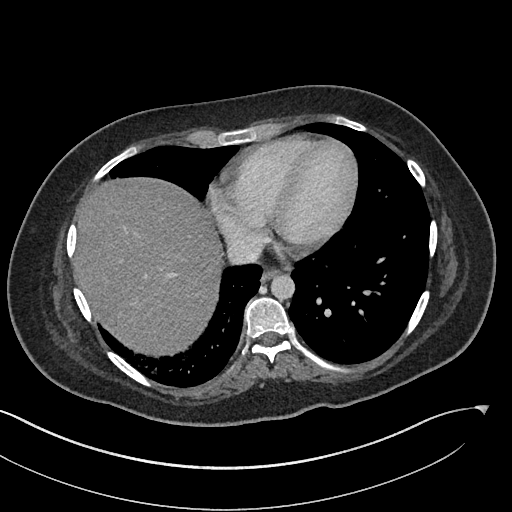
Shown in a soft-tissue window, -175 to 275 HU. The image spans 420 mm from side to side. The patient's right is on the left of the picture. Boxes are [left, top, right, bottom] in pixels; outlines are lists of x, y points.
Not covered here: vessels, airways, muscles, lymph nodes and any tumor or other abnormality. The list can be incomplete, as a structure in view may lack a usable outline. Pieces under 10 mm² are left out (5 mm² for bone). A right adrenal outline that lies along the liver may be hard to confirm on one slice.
Transverse CT slice, 15-year-old boy, with contrast.
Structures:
[{"structure": "liver", "location": ["outline 126,177 157,178 185,190 206,209 221,241 220,286 211,316 188,347 166,357 138,353 111,335 96,317 76,277 77,224 82,202 99,183"]},
{"structure": "right lung", "location": ["outline 245,264 259,267 259,288 244,308 235,351 225,367 211,379 191,387 159,383 113,351 102,337 101,329 135,353 146,356 172,356 183,352 203,332 213,314 223,270 228,266", "outline 160,145 199,148 236,146 238,150 209,184 204,197 200,200 178,185 156,177 113,178 110,176 110,171 118,163"]},
{"structure": "heart", "location": ["outline 300,132 331,137 353,152 357,181 347,217 339,229 314,250 299,251 271,243 255,261 230,264 226,240 206,202 213,179 245,148"]},
{"structure": "spinal canal", "location": ["[259, 331, 278, 345]"]},
{"structure": "esophagus", "location": ["[261, 269, 277, 281]"]},
{"structure": "left lung", "location": ["outline 319,122 364,132 399,157 419,185 429,213 427,276 423,290 399,336 378,355 358,363 339,363 318,354 298,332 288,312 296,291 291,275 296,264 310,256 314,260 314,254 343,230 358,193 360,169 354,152 343,141 306,128 with a hole 383,255 386,258 376,264 375,261 with a hole 363,289 377,289 382,294 365,296 361,292 with a hole 318,295 322,298 319,306 315,304 with a hole 325,307 332,311 328,318 323,314 with a hole 359,307 364,311 363,317 357,312"]},
{"structure": "skeleton", "location": ["[67, 225, 76, 256]", "outline 74,289 78,289 83,294 87,302 90,311 89,320 84,316 77,304 74,296", "outline 128,150 127,156 118,161 103,175 95,178 96,174 104,165 110,160", "outline 109,352 120,357 137,371 149,384 146,385 137,381 120,369 108,356", "[218, 129, 253, 145]", "[246, 298, 293, 337]", "outline 284,341 288,342 290,347 288,349 278,351 274,355 273,361 270,361 265,353 252,351 252,348 256,344 264,347 273,347 281,344", "outline 294,338 308,352 326,364 337,369 324,367 307,356 292,342", "[346, 120, 364, 129]", "outline 409,160 414,162 423,173 423,185 417,180 411,172 408,166", "outline 424,292 428,293 428,298 424,310 414,328 408,332 410,319", "[430, 222, 437, 254]"]},
{"structure": "outer skin contour", "location": ["outline 311,84 356,88 401,106 437,137 477,192 493,231 495,276 485,316 467,347 444,365 363,401 343,407 316,407 284,419 222,427 156,421 76,395 46,377 28,357 16,335 8,308 7,280 10,257 24,217 41,184 60,159 95,131 137,112"]}]